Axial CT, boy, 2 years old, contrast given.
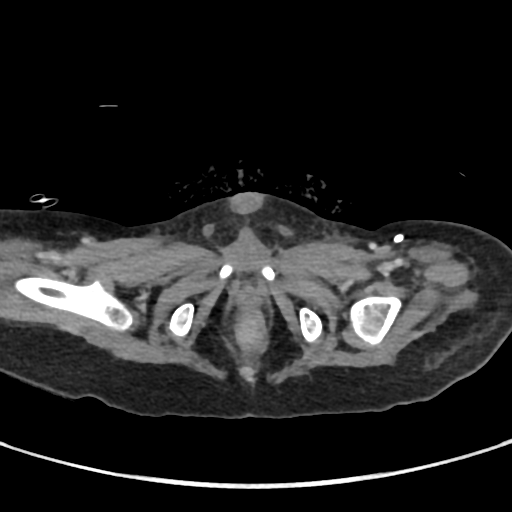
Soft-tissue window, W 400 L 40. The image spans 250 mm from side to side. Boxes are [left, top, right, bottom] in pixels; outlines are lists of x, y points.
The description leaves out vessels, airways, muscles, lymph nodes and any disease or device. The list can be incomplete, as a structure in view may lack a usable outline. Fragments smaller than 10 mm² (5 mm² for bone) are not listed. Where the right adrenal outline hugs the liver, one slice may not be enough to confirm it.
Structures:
- Rectum: [234, 309, 266, 352]
- Prostate gland: [237, 286, 262, 307]
- Upper right femur: outline 28,278 80,287 88,287 98,282 108,295 126,308 132,318 131,322 125,329 117,330 99,319 38,301 16,287 20,280
- Upper left femur: [351, 297, 400, 344]
- Remaining bones: [170, 304, 193, 335]; [220, 265, 231, 277]; [262, 267, 274, 279]; [300, 308, 321, 341]
- Body surface (skin): outline 239,192 278,196 330,221 341,220 368,229 401,220 443,220 472,226 510,244 510,339 475,372 427,401 373,413 323,414 294,419 148,417 90,399 60,397 1,376 1,209 17,208 31,212 51,207 133,225 168,220 205,202